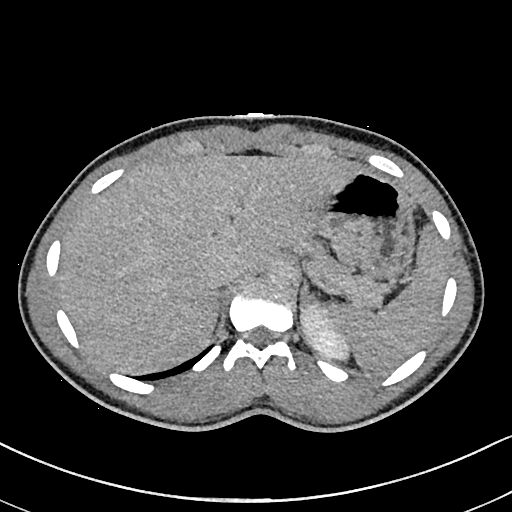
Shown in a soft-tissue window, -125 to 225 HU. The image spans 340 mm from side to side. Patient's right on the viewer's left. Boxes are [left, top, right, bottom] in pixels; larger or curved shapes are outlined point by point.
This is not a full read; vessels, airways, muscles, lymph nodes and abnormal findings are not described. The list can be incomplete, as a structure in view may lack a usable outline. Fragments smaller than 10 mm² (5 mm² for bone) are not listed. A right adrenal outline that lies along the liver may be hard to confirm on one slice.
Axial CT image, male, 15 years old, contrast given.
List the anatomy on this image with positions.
The liver is at outline 214,156 335,159 361,165 320,203 291,247 232,278 222,287 211,338 200,352 168,368 147,373 123,373 97,363 83,350 62,298 59,266 69,226 90,201 134,170 160,162; 173.7 cm². Right lung at outline 193,359 196,359 196,361 191,366 182,371 167,374 156,378 150,377 152,375 166,373 185,362; 1.0 cm². Spinal canal: [250, 328, 270, 347]. Left adrenal gland at [300, 280, 317, 307]. Left kidney at outline 308,304 315,304 320,307 343,339 349,350 349,358 346,361 321,353 312,347 304,334 300,320 300,313; 7.2 cm². The stomach is at outline 359,171 384,176 400,187 409,200 413,256 408,268 393,279 372,278 358,266 345,246 325,237 306,234 322,203; 34.3 cm². Pancreas: outline 318,244 338,262 345,266 357,268 373,282 377,284 389,282 391,290 383,296 383,305 380,308 356,305 345,297 327,294 315,284 308,275 306,264 310,259 311,250; 11.9 cm². The spleen is at outline 427,224 439,241 446,265 436,332 427,345 393,366 380,369 363,367 322,304 373,312 381,310 412,281 422,231; 33.5 cm². Small intestine at outline 331,241 348,251 354,262 353,265 346,264 336,257 335,252 330,246; 1.3 cm². Bones at [46, 241, 59, 274]; outline 59,311 62,311 69,320 75,332 77,345 73,345 70,343 58,324 57,313; outline 116,170 121,171 121,174 116,179 98,192 95,193 92,191 93,185 100,178; outline 112,374 119,374 148,384 152,387 152,389 148,393 136,393 126,390 119,387 112,381 110,378; outline 215,346 219,348 219,352 214,359 205,368 201,370 195,370 194,366; outline 239,340 246,344 250,344 258,350 263,350 277,342 283,342 289,349 294,367 291,369 288,366 289,358 284,355 272,354 260,367 249,356 246,355 238,357 233,362 232,366 227,370 224,367 224,361 231,349; [230, 296, 291, 331]; outline 320,361 323,361 342,370 346,374 346,377 341,381 332,380 321,369 318,363; outline 372,156 380,156 386,158 394,163 400,169 402,174 400,176 396,176 376,167 370,162 370,158; outline 419,352 423,352 424,357 422,362 416,369 399,381 388,385 384,383 402,364; [432, 211, 449, 238]; [442, 279, 455, 314]. Skin surface at outline 250,113 314,116 363,128 397,142 414,154 443,185 475,245 483,276 483,308 469,344 450,369 426,392 398,411 368,425 325,433 302,429 266,415 203,431 180,431 145,423 100,405 70,384 40,353 22,320 18,281 26,250 54,203 89,163 120,142 162,124 198,116 230,117.